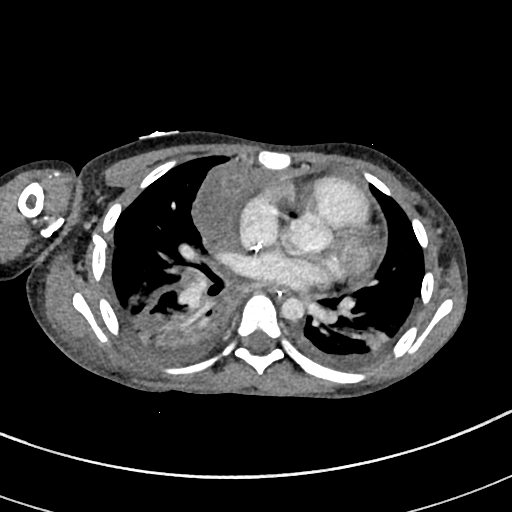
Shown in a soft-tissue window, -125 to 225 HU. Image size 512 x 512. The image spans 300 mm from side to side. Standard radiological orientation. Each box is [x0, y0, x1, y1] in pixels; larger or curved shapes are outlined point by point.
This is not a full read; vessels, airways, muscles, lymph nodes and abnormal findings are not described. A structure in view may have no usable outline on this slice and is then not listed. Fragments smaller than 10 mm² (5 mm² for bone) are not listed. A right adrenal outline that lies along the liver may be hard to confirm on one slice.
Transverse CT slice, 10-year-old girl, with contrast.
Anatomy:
- Right lung: outline 212,156 220,156 222,161 205,172 189,208 198,240 180,240 175,248 176,257 155,247 153,249 164,262 163,266 153,270 143,267 132,287 119,294 114,285 112,265 118,249 114,234 120,215 167,172 192,160
- Heart: outline 308,174 336,176 361,188 379,207 387,232 385,251 372,276 356,289 325,298 283,283 256,279 238,263 242,254 240,222 247,203 279,180
- Spinal canal: [246, 332, 270, 352]
- Esophagus: [269, 285, 291, 305]
- Left lung: outline 307,325 314,328 325,339 330,339 333,342 335,340 333,337 336,335 343,336 350,340 357,340 362,342 364,350 349,351 344,353 334,353 331,351 325,351 316,345 306,335 305,331; outline 374,190 388,196 402,210 411,225 423,257 423,276 419,293 413,296 409,312 400,323 387,322 382,329 375,325 358,323 357,319 368,312 354,311 359,299 358,292 380,282 377,274 388,250 388,220 381,203 373,193
- Skeleton: [18, 183, 44, 217]; outline 76,293 80,294 87,304 97,326 106,337 105,341 102,341 96,335 96,333 85,316 74,307 73,297; [92, 244, 105, 279]; [100, 299, 117, 333]; outline 115,204 118,204 120,207 119,215 114,224 107,231 104,231 104,218 110,208; outline 168,162 174,163 164,173 149,184 144,187 141,186 143,180 152,171; outline 232,343 234,345 227,355 223,355 221,358 213,361 202,369 186,373 171,373 168,371 171,369 186,368 210,360 214,356 220,354 226,346; outline 240,348 244,348 251,355 258,357 266,356 275,349 278,349 282,352 283,356 268,364 260,374 251,364 235,354 236,350; [239, 295, 279, 337]; [260, 152, 289, 169]; outline 283,341 286,341 301,355 325,368 343,373 358,374 363,377 355,382 342,383 315,376 307,372 295,360 286,349; [365, 174, 389, 194]; outline 448,299 452,302 451,309 433,325 419,346 412,352 406,351 400,356 396,356 394,348 400,338 408,330 415,328 416,333 411,344 413,345 425,331 438,308; [412, 220, 427, 246]; [421, 273, 433, 303]
- Outer skin contour: outline 183,130 216,132 277,144 348,142 367,146 396,161 440,203 461,238 467,269 467,300 455,332 422,366 403,379 372,393 342,398 148,392 97,375 74,362 37,322 24,285 17,279 1,281 1,174 45,159 79,166 142,136 150,139